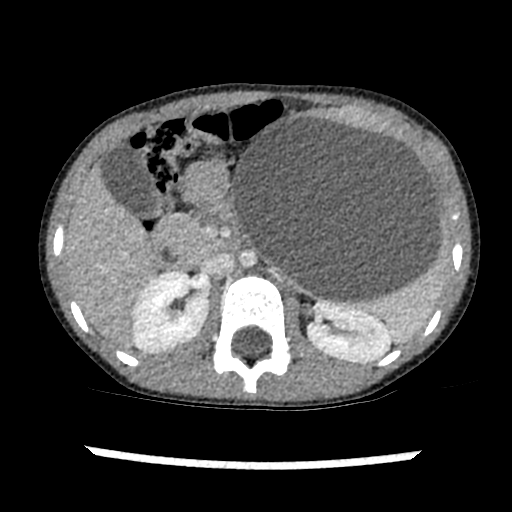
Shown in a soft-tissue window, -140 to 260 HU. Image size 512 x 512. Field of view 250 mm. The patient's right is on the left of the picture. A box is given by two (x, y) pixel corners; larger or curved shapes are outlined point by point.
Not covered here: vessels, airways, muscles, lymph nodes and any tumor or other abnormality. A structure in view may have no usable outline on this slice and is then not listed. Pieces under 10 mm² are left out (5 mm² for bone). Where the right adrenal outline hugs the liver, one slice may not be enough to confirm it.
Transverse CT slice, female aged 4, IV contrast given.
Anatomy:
Liver: outline (95, 162) (98, 163) (99, 181) (107, 196) (145, 228) (158, 268) (139, 286) (131, 301) (130, 348) (105, 339) (91, 326) (78, 303) (66, 264) (65, 245) (72, 212); area 23.5 cm²
Gallbladder: outline (124, 145) (135, 156) (151, 185) (154, 207) (143, 214) (134, 213) (118, 203) (105, 188) (100, 176) (100, 162) (104, 155) (110, 150); area 6.1 cm²
Large bowel: outline (269, 97) (284, 101) (285, 114) (240, 145) (205, 147) (185, 159) (181, 165) (176, 207) (163, 212) (150, 233) (140, 217) (156, 208) (154, 188) (146, 169) (125, 140) (135, 131) (161, 120); area 17.6 cm²
Right kidney: outline (170, 270) (184, 271) (191, 281) (191, 288) (173, 307) (180, 312) (193, 293) (203, 291) (209, 298) (207, 316) (200, 330) (188, 341) (165, 351) (146, 353) (137, 349) (132, 341) (134, 300) (150, 278); area 11.3 cm²
Duodenum: outline (167, 212) (170, 212) (170, 216) (166, 223) (167, 242) (172, 250) (184, 261) (183, 264) (178, 268) (161, 267) (156, 259) (153, 245) (152, 235) (154, 229) (162, 215); area 2.2 cm²
Pancreas: (167, 213)-(213, 261); area 3.6 cm²
Small bowel: outline (209, 156) (224, 156) (230, 160) (228, 193) (233, 217) (233, 223) (231, 224) (216, 222) (204, 217) (181, 197) (182, 181) (187, 165) (193, 160); area 6.6 cm²
Spleen: outline (344, 104) (382, 114) (407, 130) (433, 162) (446, 199) (451, 247) (443, 289) (426, 322) (402, 345) (395, 345) (392, 333) (379, 317) (309, 295) (282, 277) (248, 244) (233, 209) (231, 186) (236, 163) (259, 134) (293, 114); area 88.1 cm²
Vertebral canal: (232, 325)-(270, 358)
Left kidney: outline (316, 302) (332, 304) (380, 321) (391, 337) (389, 351) (376, 361) (357, 363) (318, 349) (310, 342) (306, 332) (306, 325) (315, 319) (314, 304); area 8.8 cm²
Bone: (53, 226)-(63, 255); (71, 302)-(88, 331); (116, 351)-(138, 366); outline (249, 276) (267, 280) (277, 289) (283, 307) (284, 336) (288, 339) (287, 352) (290, 357) (286, 370) (281, 375) (270, 371) (263, 372) (256, 380) (254, 393) (244, 389) (244, 379) (237, 372) (230, 370) (218, 373) (214, 367) (214, 337) (220, 334) (223, 296) (227, 294) (229, 287) with a hole (248, 324) (260, 326) (272, 337) (271, 357) (259, 361) (251, 369) (233, 357) (230, 351) (233, 333); (378, 350)-(400, 365); (424, 310)-(440, 335); (452, 215)-(457, 219); (452, 244)-(462, 269)
Body surface (skin): outline (225, 83) (339, 85) (381, 92) (407, 104) (432, 122) (449, 141) (463, 166) (475, 201) (480, 242) (477, 276) (469, 303) (452, 332) (428, 358) (371, 395) (340, 405) (306, 410) (198, 407) (151, 399) (122, 386) (103, 371) (66, 332) (48, 301) (39, 269) (40, 224) (54, 181) (76, 147) (102, 122) (132, 106) (180, 90)